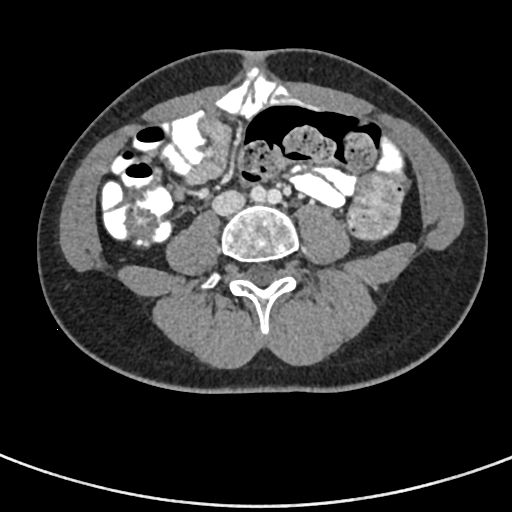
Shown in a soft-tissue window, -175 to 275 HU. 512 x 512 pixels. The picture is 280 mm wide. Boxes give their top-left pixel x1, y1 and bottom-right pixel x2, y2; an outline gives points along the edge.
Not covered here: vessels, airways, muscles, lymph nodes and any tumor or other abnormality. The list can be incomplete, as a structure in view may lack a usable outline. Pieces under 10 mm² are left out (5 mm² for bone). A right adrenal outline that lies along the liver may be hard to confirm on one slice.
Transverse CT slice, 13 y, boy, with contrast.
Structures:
- Large intestine: outline [149, 124, 159, 124, 167, 135, 153, 157, 152, 165, 173, 204, 172, 231, 160, 243, 137, 247, 117, 240, 107, 232, 102, 220, 101, 195, 112, 177, 111, 166, 116, 156, 139, 129]; outline [280, 104, 368, 116, 380, 124, 383, 129, 381, 153, 372, 171, 404, 172, 410, 180, 399, 223, 389, 235, 375, 241, 354, 236, 348, 225, 348, 213, 360, 176, 338, 166, 295, 163, 282, 168, 265, 183, 249, 189, 240, 187, 238, 158, 244, 129, 257, 112]
- Small intestine: outline [252, 66, 269, 73, 294, 97, 320, 109, 298, 103, 271, 103, 240, 120, 222, 174, 213, 181, 191, 187, 183, 201, 177, 201, 155, 165, 156, 157, 169, 136, 163, 122, 203, 108, 239, 84]; outline [300, 165, 329, 166, 354, 175, 356, 182, 353, 192, 339, 208, 331, 208, 320, 203, 281, 179, 280, 173, 284, 169]; outline [386, 136, 392, 139, 403, 151, 406, 159, 406, 166, 404, 169, 375, 169, 382, 156, 384, 149, 384, 139]
- Bones: x1=202 y1=274 x2=219 y2=287; outline [254, 206, 271, 208, 285, 215, 294, 228, 298, 242, 297, 249, 281, 257, 260, 261, 242, 261, 224, 253, 222, 251, 224, 229, 239, 212]; outline [288, 276, 292, 277, 295, 280, 295, 287, 288, 292, 280, 294, 274, 300, 268, 314, 268, 331, 267, 333, 263, 333, 260, 328, 260, 318, 253, 301, 247, 296, 233, 294, 229, 284, 234, 280, 247, 280, 261, 290, 265, 290, 276, 280]
- Skin surface: outline [224, 48, 242, 51, 309, 48, 360, 64, 414, 100, 467, 161, 479, 185, 487, 219, 487, 257, 483, 278, 475, 300, 457, 330, 416, 367, 375, 385, 334, 393, 191, 393, 143, 383, 105, 367, 77, 347, 56, 322, 40, 283, 36, 236, 46, 193, 62, 160, 88, 125, 135, 82, 175, 60]